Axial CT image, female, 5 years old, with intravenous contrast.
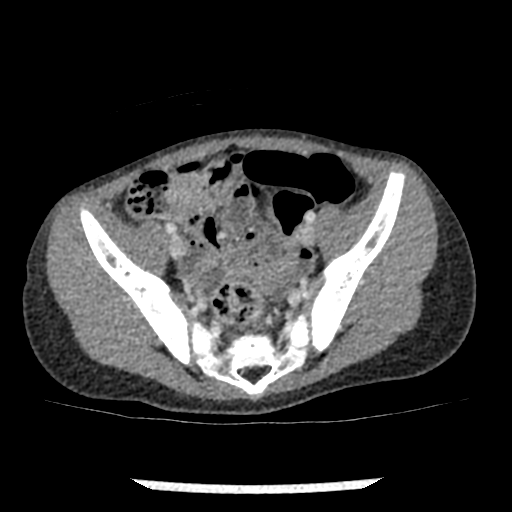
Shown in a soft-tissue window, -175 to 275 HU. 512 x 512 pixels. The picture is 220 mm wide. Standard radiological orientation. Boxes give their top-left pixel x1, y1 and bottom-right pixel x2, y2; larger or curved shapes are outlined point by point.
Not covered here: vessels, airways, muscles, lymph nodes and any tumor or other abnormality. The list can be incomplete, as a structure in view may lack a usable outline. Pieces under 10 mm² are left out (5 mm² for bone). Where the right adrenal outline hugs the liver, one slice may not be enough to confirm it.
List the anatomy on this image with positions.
| Structure | Location |
|---|---|
| Large intestine | outline [197, 159, 203, 163, 201, 168, 174, 177, 165, 190, 165, 199, 169, 203, 198, 210, 203, 214, 195, 227, 189, 230, 181, 223, 164, 218, 154, 217, 135, 220, 128, 216, 125, 209, 125, 195, 128, 185, 135, 175, 152, 168, 170, 168]; outline [252, 148, 296, 153, 334, 152, 345, 161, 356, 182, 355, 191, 347, 200, 334, 205, 316, 202, 314, 208, 303, 216, 298, 231, 295, 270, 281, 289, 267, 296, 262, 292, 266, 282, 286, 253, 270, 200, 283, 189, 312, 196, 303, 189, 263, 186, 246, 178, 241, 165, 246, 152] |
| Small intestine | outline [239, 150, 243, 151, 239, 163, 243, 177, 252, 184, 274, 190, 268, 205, 283, 253, 260, 288, 245, 279, 230, 279, 213, 286, 206, 297, 197, 297, 178, 273, 177, 262, 186, 255, 178, 227, 183, 226, 192, 232, 202, 222, 204, 212, 196, 207, 173, 203, 167, 193, 174, 180, 198, 173, 214, 156]; outline [302, 246, 311, 247, 314, 250, 316, 256, 314, 269, 311, 273, 303, 277, 292, 290, 282, 300, 279, 301, 275, 298, 275, 296, 289, 284, 295, 275, 300, 262, 300, 250] |
| Rectum | outline [236, 280, 244, 281, 254, 287, 263, 296, 266, 303, 266, 309, 262, 319, 250, 328, 238, 328, 224, 323, 215, 314, 210, 304, 210, 294, 216, 287] |
| Bones | outline [83, 209, 94, 217, 127, 258, 144, 271, 158, 277, 168, 287, 171, 300, 187, 322, 190, 355, 187, 363, 180, 361, 169, 350, 129, 294, 100, 265, 81, 222, 80, 214]; outline [302, 315, 307, 324, 309, 338, 303, 347, 305, 349, 303, 362, 270, 382, 260, 393, 250, 394, 240, 387, 208, 375, 197, 362, 199, 356, 194, 352, 192, 343, 192, 328, 195, 323, 209, 333, 217, 328, 218, 333, 212, 338, 211, 344, 222, 354, 243, 336, 265, 336, 274, 350, 273, 355, 279, 357, 288, 351, 291, 344, 286, 327] with a hole [254, 363, 267, 363, 272, 368, 253, 385, 239, 376, 236, 370]; outline [391, 172, 404, 176, 392, 229, 381, 249, 364, 270, 331, 341, 319, 350, 312, 344, 311, 311, 325, 283, 324, 270, 360, 240, 375, 215] |
| Skin surface | outline [247, 129, 291, 131, 333, 143, 392, 152, 410, 160, 428, 176, 457, 218, 473, 261, 475, 308, 460, 346, 443, 363, 421, 375, 344, 389, 283, 411, 258, 416, 173, 413, 136, 403, 91, 399, 61, 385, 37, 359, 23, 316, 29, 253, 50, 210, 80, 184, 164, 148, 199, 136] |